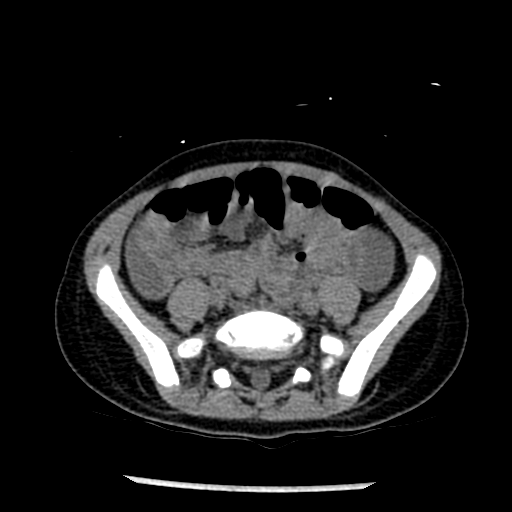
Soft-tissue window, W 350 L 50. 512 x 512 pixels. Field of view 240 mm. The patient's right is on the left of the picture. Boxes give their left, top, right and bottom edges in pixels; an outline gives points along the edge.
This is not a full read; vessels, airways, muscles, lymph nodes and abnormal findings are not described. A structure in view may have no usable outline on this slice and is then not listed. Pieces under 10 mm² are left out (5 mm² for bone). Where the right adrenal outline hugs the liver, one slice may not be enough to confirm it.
Pediatric CT, axial slice, 4-year-old girl.
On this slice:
Large bowel: outline (134, 228) (144, 247) (173, 278) (171, 290) (160, 299) (149, 300) (144, 298) (135, 288) (128, 273) (124, 258) (124, 247) (129, 233); outline (227, 250) (244, 251) (250, 256) (257, 269) (258, 279) (256, 287) (252, 294) (244, 299) (237, 299) (233, 296) (226, 278) (209, 259) (212, 255). Small bowel: outline (260, 165) (330, 182) (367, 199) (394, 249) (393, 271) (385, 286) (369, 291) (343, 273) (332, 273) (318, 284) (318, 311) (310, 315) (294, 306) (280, 306) (265, 293) (260, 286) (258, 263) (243, 247) (216, 245) (206, 256) (215, 270) (214, 274) (178, 277) (142, 239) (134, 223) (136, 214) (159, 190). Bone at outline (106, 265) (109, 267) (117, 288) (130, 310) (148, 330) (164, 343) (178, 378) (177, 384) (165, 386) (156, 379) (140, 342) (124, 321) (97, 294) (98, 275) (100, 270); left=178, top=338, right=201, bottom=356; left=214, top=368, right=230, bottom=387; outline (255, 311) (271, 312) (287, 318) (299, 327) (301, 336) (289, 347) (281, 346) (278, 348) (234, 346) (217, 338) (217, 332) (228, 321); left=293, top=367, right=309, bottom=382; left=321, top=336, right=343, bottom=355; left=325, top=358, right=331, bottom=367; outline (420, 255) (424, 256) (435, 270) (432, 282) (424, 294) (398, 320) (382, 340) (369, 363) (359, 390) (353, 395) (340, 393) (338, 391) (339, 382) (352, 354) (359, 343) (394, 308) (408, 281) (415, 261). Body surface (skin): outline (238, 138) (297, 140) (336, 152) (364, 170) (443, 237) (463, 283) (467, 338) (454, 371) (424, 403) (400, 417) (359, 433) (318, 432) (275, 439) (220, 439) (150, 423) (131, 415) (93, 391) (72, 370) (58, 343) (54, 306) (68, 256) (82, 229) (107, 204) (167, 158) (196, 146).